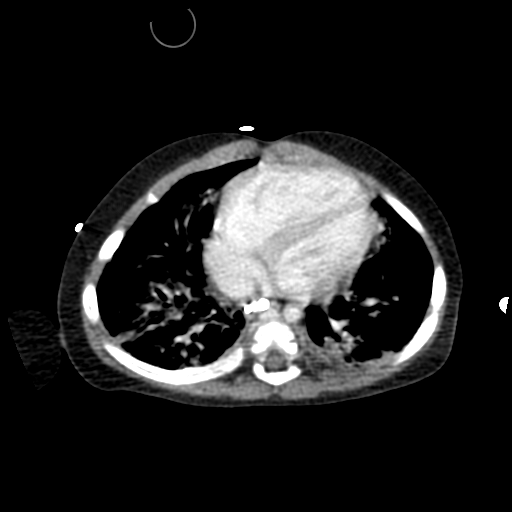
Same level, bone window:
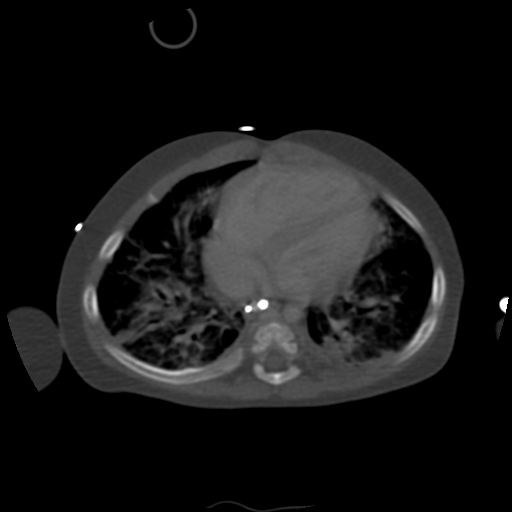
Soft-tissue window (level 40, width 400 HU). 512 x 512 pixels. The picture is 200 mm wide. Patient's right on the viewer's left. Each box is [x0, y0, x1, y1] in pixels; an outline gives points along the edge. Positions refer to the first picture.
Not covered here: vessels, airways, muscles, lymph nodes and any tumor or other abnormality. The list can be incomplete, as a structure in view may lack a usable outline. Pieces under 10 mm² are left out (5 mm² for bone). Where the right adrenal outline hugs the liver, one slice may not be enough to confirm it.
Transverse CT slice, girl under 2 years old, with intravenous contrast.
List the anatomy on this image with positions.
Spinal canal: [263, 348, 286, 369]
Right lung: outline 243,160 253,163 220,185 199,192 195,201 182,205 181,219 173,218 175,233 180,234 180,226 184,229 186,245 183,257 188,264 183,272 187,280 176,278 167,269 168,275 162,280 146,281 140,298 133,305 138,312 129,326 111,333 100,313 98,284 106,266 141,214 186,177; [188, 210, 211, 241]
Left lung: [306, 308, 329, 342]; outline 388,208 421,239 433,270 431,291 421,320 411,336 396,348 376,347 375,354 366,357 362,347 369,343 366,336 372,332 372,328 355,330 353,318 360,309 367,309 364,315 377,322 385,316 392,318 393,303 400,300 397,293 383,297 362,291 358,285 364,279 360,274 363,265 392,241 394,231 386,212
Heart: outline 270,162 346,170 365,188 375,214 377,230 361,261 335,290 318,299 301,301 279,294 230,299 213,285 206,273 204,244 213,231 225,187 242,172
Esophagus: [240, 296, 289, 319]
Bones: [83, 285, 98, 320]; [99, 230, 122, 259]; outline 107,344 121,350 136,360 151,366 172,371 190,367 211,366 233,355 239,348 242,351 242,356 236,366 219,375 192,383 172,384 152,379 129,368 110,353 105,346; [148, 194, 156, 201]; outline 272,320 287,326 293,335 292,339 289,341 295,343 296,351 294,354 290,354 278,346 275,342 272,342 266,348 266,358 263,361 260,361 251,349 252,346 257,342 254,336 260,326; [254, 364, 299, 384]; outline 387,195 397,200 415,217 421,226 421,231 412,226 393,207 388,201 386,197; outline 438,267 441,268 445,279 445,293 443,301 437,310 437,321 434,330 419,349 407,358 398,361 398,358 401,353 413,339 423,322 433,311 433,306 431,302 432,289 435,271
Skin surface: outline 305,131 335,132 373,146 416,179 442,212 459,257 462,288 453,342 447,357 434,372 403,387 343,402 221,408 107,390 71,371 39,378 29,370 14,335 16,317 26,310 45,308 53,302 66,256 79,226 134,165 163,146 201,134 223,132 274,138